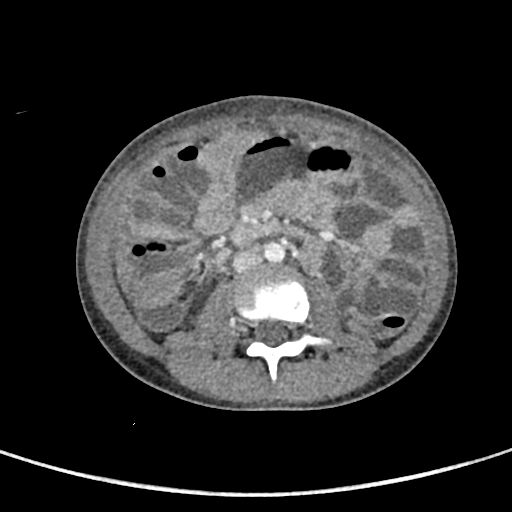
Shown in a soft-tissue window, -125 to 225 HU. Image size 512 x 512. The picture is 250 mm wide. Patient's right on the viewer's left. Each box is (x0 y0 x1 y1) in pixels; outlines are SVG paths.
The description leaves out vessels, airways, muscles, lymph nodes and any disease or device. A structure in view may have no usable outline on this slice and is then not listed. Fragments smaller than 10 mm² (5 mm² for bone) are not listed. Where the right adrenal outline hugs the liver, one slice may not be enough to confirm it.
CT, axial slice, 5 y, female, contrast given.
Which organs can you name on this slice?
Large intestine and small intestine.
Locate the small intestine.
Outline M246 125L296 128L350 144L374 156L392 174L416 207L427 235V278L421 301L413 314L408 316L390 311L370 317L344 315L330 298L323 281L302 269L299 260L302 238L287 234L266 235L263 227L276 218L280 224L303 228L347 250L353 258L359 255L361 247L324 228L318 229L270 209L239 215L228 229L208 237L192 252L181 251L164 240L133 234L119 236L116 233L122 206L148 170L153 178L162 179L168 173L162 163L167 157L173 155L180 162H193L204 144L213 137L229 128Z.
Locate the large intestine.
Outline M126 236L164 242L187 258L185 312L181 322L170 331H155L142 326L126 300L115 266L116 245Z; (152 165 166 177); (177 145 198 161); (346 313 408 339).
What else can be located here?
- Bones: (242 282 308 321); outline M304 336L319 338L322 341L318 343H307L302 350L296 355H282L277 361L275 379L272 378L268 362L262 355L251 356L247 353V349L254 342H260L268 347L275 348L286 342L298 341Z
- Skin surface: outline M244 95L308 99L347 110L374 123L415 156L431 177L447 208L456 244L457 279L445 325L413 369L365 398L340 406L309 410L241 411L192 403L160 391L125 370L101 344L84 312L76 279V242L84 209L105 169L130 141L161 120L202 104Z